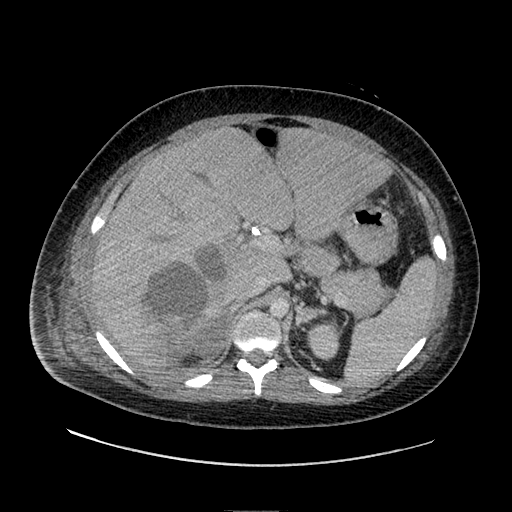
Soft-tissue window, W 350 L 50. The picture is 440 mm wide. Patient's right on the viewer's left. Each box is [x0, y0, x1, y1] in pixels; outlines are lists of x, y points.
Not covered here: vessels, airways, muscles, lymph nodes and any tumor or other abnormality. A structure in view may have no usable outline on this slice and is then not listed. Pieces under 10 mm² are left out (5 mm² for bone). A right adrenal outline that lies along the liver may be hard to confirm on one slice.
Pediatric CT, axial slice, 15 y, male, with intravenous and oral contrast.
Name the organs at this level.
Liver, right adrenal gland, spinal canal, large intestine, left adrenal gland, left kidney, pancreas, stomach and spleen.
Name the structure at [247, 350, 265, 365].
Spinal canal.
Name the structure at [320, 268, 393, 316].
Pancreas.
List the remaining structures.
- Liver: outline 221,126 243,130 272,159 278,152 283,130 295,127 323,132 372,154 394,171 348,209 335,230 321,240 338,254 341,264 337,268 312,277 298,262 290,263 291,280 267,286 236,309 231,305 224,307 207,323 193,348 177,363 162,370 144,369 121,352 97,313 91,291 91,268 96,247 118,200 149,161 178,144
- Right adrenal gland: outline 226,310 230,313 230,321 227,338 223,349 215,359 209,362 205,362 195,354 196,344 209,325 221,313
- Large intestine: [252, 126, 277, 148]
- Left adrenal gland: outline 293,306 316,308 324,310 326,312 298,325 296,322 297,313
- Left kidney: [307, 323, 338, 360]
- Stomach: outline 362,202 368,202 384,208 393,218 396,227 397,237 393,254 389,259 377,265 364,263 339,235 340,227 348,213
- Spleen: outline 424,255 433,258 436,268 435,296 425,328 380,379 364,386 347,382 343,377 343,369 357,322 377,316 395,297 407,270
- Bones: [92, 216, 104, 232]; outline 97,332 99,332 108,341 131,370 131,372 125,370 117,364 106,353 97,339; [186, 374, 211, 387]; [236, 337, 277, 351]; outline 241,359 244,359 247,363 255,368 260,368 272,359 274,359 276,362 276,367 267,372 263,376 260,385 260,392 258,394 254,391 255,387 251,376 247,372 242,371 237,366 238,362; outline 311,378 318,379 327,384 333,385 339,388 340,391 334,393 322,392 310,383 309,381; outline 422,338 424,338 425,341 420,350 407,364 402,368 398,369 397,367 404,356; [433, 236, 445, 259]
- Skin surface: outline 228,84 307,88 369,100 388,109 419,133 446,169 465,207 475,237 479,257 479,299 473,328 459,360 450,373 421,399 387,415 347,425 301,429 202,427 154,419 105,403 60,383 38,359 28,321 32,279 48,229 75,180 105,143 143,110 183,92